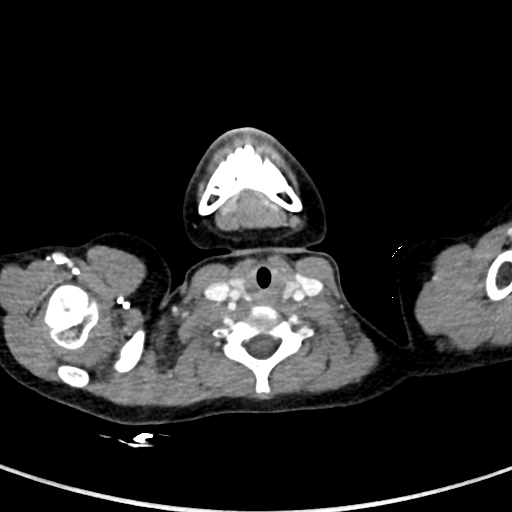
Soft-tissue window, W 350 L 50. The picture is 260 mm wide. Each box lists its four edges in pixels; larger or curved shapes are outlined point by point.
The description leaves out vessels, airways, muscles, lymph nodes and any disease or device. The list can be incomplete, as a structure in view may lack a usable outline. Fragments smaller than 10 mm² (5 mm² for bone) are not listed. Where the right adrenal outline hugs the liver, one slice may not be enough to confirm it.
Transverse CT slice, girl aged 6, contrast given.
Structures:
- Spinal canal: left=246, top=334, right=279, bottom=359
- Esophagus: left=255, top=290, right=276, bottom=305
- Bones: left=45, top=285, right=97, bottom=348; left=58, top=366, right=88, bottom=386; outline (139, 331) (143, 333) (142, 348) (139, 358) (135, 364) (127, 371) (119, 371) (116, 368) (116, 364) (121, 357) (122, 348); outline (247, 144) (253, 148) (263, 163) (267, 159) (280, 172) (300, 201) (301, 208) (298, 211) (290, 211) (272, 201) (263, 192) (245, 187) (230, 196) (212, 212) (205, 215) (199, 212) (199, 204) (214, 172) (231, 153) (239, 147) (242, 149); outline (239, 322) (246, 323) (258, 331) (240, 342) (240, 345) (245, 351) (257, 360) (266, 360) (271, 357) (282, 343) (282, 339) (279, 336) (270, 333) (282, 322) (286, 322) (290, 330) (301, 340) (296, 351) (281, 359) (271, 368) (267, 375) (269, 390) (266, 392) (258, 392) (256, 390) (256, 375) (249, 367) (228, 357) (225, 353) (224, 347) (228, 343) (225, 334) (230, 334) (233, 331) (232, 325); left=253, top=306, right=275, bottom=318; left=486, top=251, right=511, bottom=299
- Skin surface: outline (243, 127) (261, 130) (277, 139) (307, 171) (325, 210) (324, 246) (337, 267) (346, 296) (366, 318) (390, 334) (398, 333) (401, 328) (396, 271) (402, 255) (422, 240) (474, 230) (510, 202) (510, 362) (451, 375) (417, 377) (375, 399) (350, 407) (223, 414) (147, 429) (117, 425) (63, 406) (1, 371) (1, 253) (49, 245) (74, 245) (102, 234) (123, 232) (151, 243) (176, 272) (186, 270) (197, 258) (197, 251) (182, 219) (186, 187) (207, 148) (222, 134)